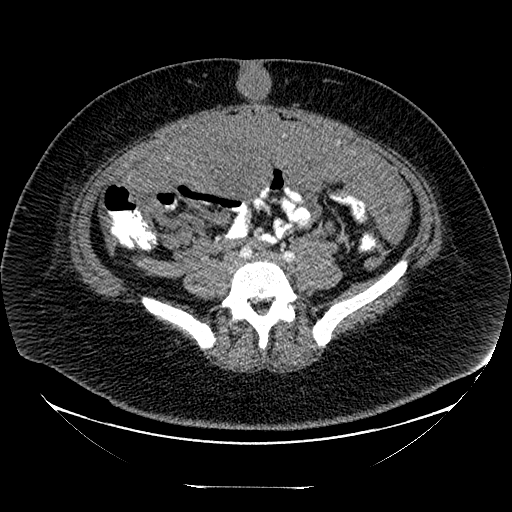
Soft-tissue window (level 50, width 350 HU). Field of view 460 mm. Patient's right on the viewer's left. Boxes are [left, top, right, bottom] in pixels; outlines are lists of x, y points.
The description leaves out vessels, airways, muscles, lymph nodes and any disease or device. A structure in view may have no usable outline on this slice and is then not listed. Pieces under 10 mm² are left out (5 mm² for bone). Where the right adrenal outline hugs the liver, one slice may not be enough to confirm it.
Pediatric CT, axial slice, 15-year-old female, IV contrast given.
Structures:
- Small intestine: outline 275,165 283,169 288,186 304,198 302,204 312,218 306,231 290,233 276,243 241,238 219,240 215,236 235,219 231,211 181,198 177,207 169,210 154,197 157,191 171,190 182,182 193,190 238,199 252,198 264,188
- Large intestine: outline 109,182 117,182 129,187 148,216 158,240 157,245 150,251 140,252 128,249 115,243 109,236 109,223 101,205 102,194; outline 339,192 358,196 367,205 371,220 378,232 377,244 372,250 359,253 358,248 361,241 360,230 353,219 351,209 347,205 331,199 327,195
- Bones: outline 144,298 155,300 162,304 178,309 189,314 200,323 205,324 210,329 215,339 214,342 209,347 202,347 192,334 186,329 150,311 143,302; outline 255,262 276,265 286,277 296,296 295,299 288,302 294,311 292,320 287,321 279,318 270,327 266,345 263,348 259,344 260,337 256,329 245,318 233,318 230,307 222,304 230,293 232,280 237,270 246,264 with a hole 256,295 261,298 273,295 276,297 268,312 263,316 259,316 246,301 247,298; outline 403,261 406,264 406,268 402,275 391,286 371,301 345,316 332,330 329,341 323,345 318,344 314,337 313,329 332,306 363,292
- Skin surface: outline 204,58 288,58 324,62 353,70 403,95 443,130 484,197 511,268 510,292 500,331 490,358 479,371 360,421 292,433 247,433 193,429 141,417 85,391 20,353 2,296 0,258 17,201 41,156 69,120 103,92 150,70